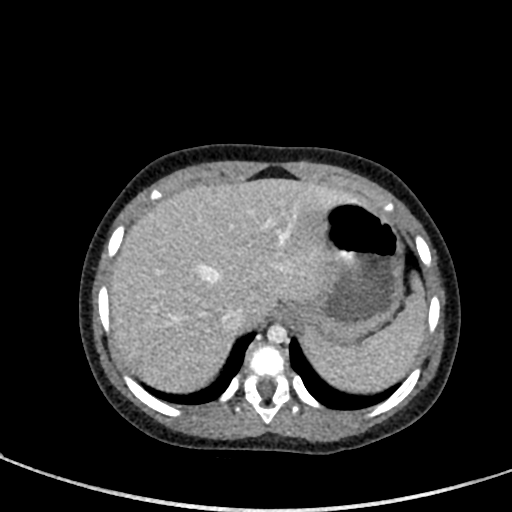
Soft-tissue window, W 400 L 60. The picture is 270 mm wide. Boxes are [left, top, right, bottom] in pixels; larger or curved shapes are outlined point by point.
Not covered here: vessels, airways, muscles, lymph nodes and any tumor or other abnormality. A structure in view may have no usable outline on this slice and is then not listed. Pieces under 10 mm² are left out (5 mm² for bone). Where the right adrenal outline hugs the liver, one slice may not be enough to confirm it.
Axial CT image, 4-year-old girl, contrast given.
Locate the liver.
Outline 264,179 317,184 357,197 356,202 335,203 325,212 322,236 329,274 323,292 305,301 277,300 262,324 251,331 245,328 246,315 242,311 226,311 219,320 223,329 232,334 232,340 223,362 208,383 190,392 169,391 148,384 124,364 114,337 110,289 127,231 150,210 178,193.
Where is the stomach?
Outline 338,204 364,205 378,211 394,225 403,254 403,287 397,308 384,325 352,345 332,342 288,311 288,302 312,302 328,287 331,266 324,228 328,210.
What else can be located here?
Spinal canal: [258, 381, 275, 398]
Right lung: outline 250,335 251,338 243,352 243,358 241,360 239,368 229,380 227,386 216,397 208,401 202,401 200,403 184,403 169,398 187,398 200,392 204,392 211,386 213,386 226,371 230,363 230,359 234,353 234,347 243,338
Left lung: outline 293,341 296,342 301,353 317,376 332,389 343,394 357,397 373,397 384,393 387,394 375,403 354,409 339,409 325,405 306,388 302,378 292,367 290,361 290,345
Esophagus: [273, 303, 287, 319]
Spleen: outline 412,270 418,274 423,287 426,325 421,349 407,373 394,384 372,392 347,390 323,377 306,356 300,338 310,355 322,359 329,355 332,346 353,347 380,332 395,320 412,294
Pancreas: [304, 327, 329, 357]
Bones: [98, 287, 108, 329]; [108, 227, 123, 255]; outline 126,377 136,383 151,396 177,410 179,413 174,416 168,415 155,410 144,403 130,389 126,382; [151, 190, 160, 198]; [221, 378, 237, 401]; outline 268,346 275,349 283,360 283,368 280,374 287,381 287,393 289,397 267,423 256,411 253,405 246,399 245,382 250,376 257,375 250,366 254,352 260,348 with a hole 265,373 275,376 278,383 272,398 276,406 269,409 261,408 258,405 261,398 255,388 257,376; [293, 376, 318, 407]; outline 415,370 419,371 418,376 409,393 402,400 389,409 375,415 370,415 378,406 384,403; [416, 237, 430, 264]; [428, 297, 439, 330]
Skin surface: outline 219,143 322,147 362,156 399,177 426,209 453,263 459,292 460,325 457,348 445,385 434,403 413,423 378,441 332,455 211,451 159,441 131,424 107,400 88,364 79,326 80,279 92,237 113,201 145,166 177,150